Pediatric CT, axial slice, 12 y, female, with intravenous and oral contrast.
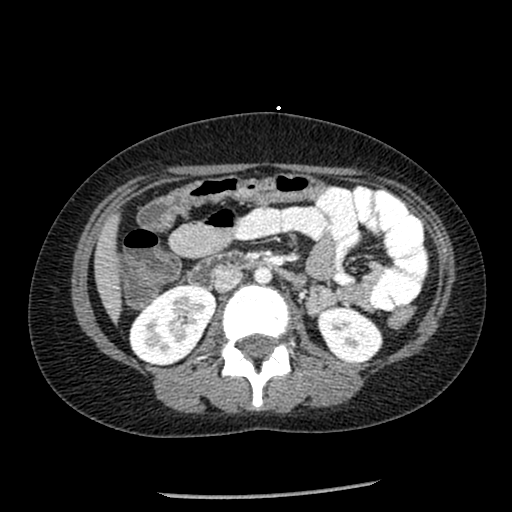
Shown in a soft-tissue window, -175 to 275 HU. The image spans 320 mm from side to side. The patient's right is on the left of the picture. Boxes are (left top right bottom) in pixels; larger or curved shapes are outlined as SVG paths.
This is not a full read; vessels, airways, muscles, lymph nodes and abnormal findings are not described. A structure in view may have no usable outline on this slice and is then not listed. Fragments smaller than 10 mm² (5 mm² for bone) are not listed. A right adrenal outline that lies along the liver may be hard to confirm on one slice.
On this slice:
- Liver: (95 210 121 323)
- Large intestine: outline M276 172L314 175L323 180L326 187L313 200L273 202L265 206L224 199L194 208L186 219L177 214L171 228L159 240L163 250L173 252L180 259L177 277L164 285L158 295L140 310L125 302L118 251L123 234L137 224L139 208L193 180L221 175L261 179Z; (387 304 417 329)
- Right kidney: outline M179 285L206 289L215 299V310L199 341L184 358L168 365L146 363L137 358L130 347V326L156 298Z
- Small intestine: outline M360 185L395 195L424 226L426 279L413 300L390 311L373 313L341 302L322 309L316 316L309 315L305 301L318 280H309L299 290L292 286L298 273L304 269L313 245L314 239L304 232L285 231L233 241L215 253L198 257L181 255L168 243L169 235L178 226L202 218L219 207L244 213L258 207L312 206L329 187L352 189Z
- Duodenum: outline M228 250H237L256 260L293 271L296 276L292 281H290L274 270L265 266L236 268L221 265L217 267L213 273L211 289L196 283H191L187 280L188 272L197 261Z
- Left kidney: outline M332 307L351 308L375 324L380 332L382 343L372 357L362 362H346L330 351L320 334L317 321L322 311Z
- Skeleton: outline M243 287L269 290L278 294L288 312L285 330L276 337L253 333L237 339L233 344L252 364L257 374L276 347L283 345L288 352L289 371L281 376H272L265 382L262 387V403L258 407L252 403V385L245 376L222 374L225 365L222 351L229 341L224 331V311L230 299Z
- Outer skin contour: outline M247 112H286L357 130L407 156L445 190L468 221L483 259L485 312L477 343L457 376L427 404L396 419L362 429L328 433L258 429L204 437H146L103 425L70 406L47 382L36 361L28 328V298L42 244L71 196L97 169L121 151L176 126Z